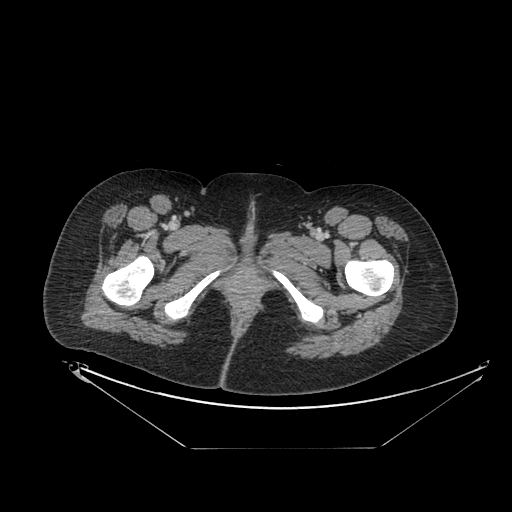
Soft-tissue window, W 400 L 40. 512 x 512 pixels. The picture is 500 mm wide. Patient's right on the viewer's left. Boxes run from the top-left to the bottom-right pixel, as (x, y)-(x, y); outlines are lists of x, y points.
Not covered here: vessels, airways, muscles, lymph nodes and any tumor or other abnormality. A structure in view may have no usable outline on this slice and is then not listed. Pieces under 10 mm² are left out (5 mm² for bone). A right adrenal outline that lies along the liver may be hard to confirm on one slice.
Axial CT image, 16 y, female, with intravenous and oral contrast.
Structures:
- Right proximal femur: (103, 256)-(153, 305); 15.3 cm²
- Left proximal femur: (345, 260)-(393, 295); 13.6 cm²
- Other bones: outline (217, 271) (218, 274) (194, 298) (187, 309) (187, 313) (185, 315) (173, 318) (165, 311) (166, 304) (184, 296) (205, 277); outline (275, 271) (285, 276) (306, 299) (321, 308) (322, 316) (317, 321) (309, 321) (302, 317) (302, 312) (296, 301) (284, 285) (275, 276)
- Skin surface: outline (138, 168) (182, 172) (201, 182) (233, 172) (262, 172) (288, 178) (306, 190) (342, 184) (375, 184) (397, 192) (427, 221) (443, 251) (457, 294) (453, 328) (438, 345) (379, 375) (344, 389) (303, 397) (246, 397) (220, 389) (192, 389) (95, 353) (65, 347) (50, 334) (42, 306) (44, 283) (62, 228) (73, 208) (89, 190) (110, 176)